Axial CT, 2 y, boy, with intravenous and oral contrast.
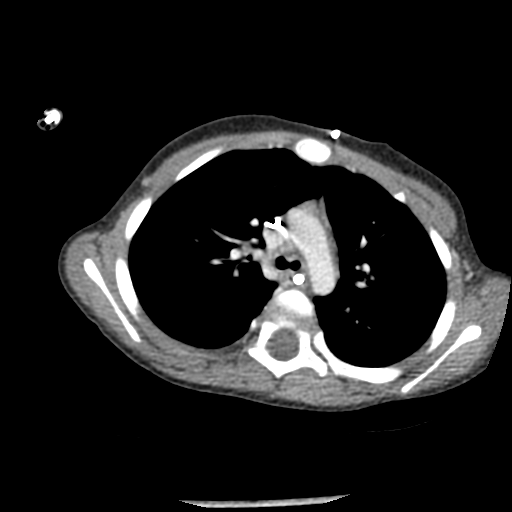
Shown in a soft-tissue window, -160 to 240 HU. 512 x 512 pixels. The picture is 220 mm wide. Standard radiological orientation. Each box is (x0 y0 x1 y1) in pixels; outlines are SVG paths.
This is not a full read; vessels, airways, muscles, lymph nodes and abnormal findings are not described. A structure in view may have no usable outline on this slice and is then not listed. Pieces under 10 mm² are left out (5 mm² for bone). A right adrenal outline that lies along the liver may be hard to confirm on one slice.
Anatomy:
- Right lung: outline M237 150L289 151L291 204L271 220L261 222L254 215L247 224L259 229L256 235L234 237L208 227L220 239L234 245L225 257H210L205 260L206 264H231V277L239 278L241 265L254 263L264 278L275 286L241 335L225 345L201 347L173 337L147 313L130 273V247L150 209L173 186L205 164Z
- Spinal canal: (267 328 299 361)
- Esophagus: (282 272 307 288)
- Thymus: (299 196 328 225)
- Left lung: outline M302 162L313 168L335 166L372 180L408 209L431 242L443 268L445 298L424 341L397 361L379 366L356 365L337 356L326 342L315 299L328 296L336 288L342 275L340 251L324 196L300 198Z with a hole M362 261L370 265L376 279L369 283V288L361 290L352 281L361 277L353 267Z
- Skeleton: outline M86 259H90L97 268L107 290L117 307L135 330L139 338L138 341H136L130 335L117 314L112 303L102 289L88 275L84 269V262Z; outline M118 259H121L125 263L129 274L131 285L136 298L135 314L130 311L124 302L117 286L115 269L116 262Z; (125 198 150 238); outline M213 150L219 151L211 158L187 174L178 179L176 178L184 168L200 156Z; outline M280 318L292 323V325H281L271 333L264 345V349L267 353L278 361L286 362L294 358L300 350V335L298 332H306L309 335L310 349L326 365V373L324 375H320L312 367L302 366L277 376L250 355L248 350L256 346L262 329V324L264 322L276 324Z; (252 321 256 327); (277 290 311 314); (296 139 329 162); outline M319 332H321L323 342L326 348L340 362L359 368L394 369L398 371L397 375L388 381L375 383L336 373L329 364L327 358L314 343V337Z; (396 194 403 200); outline M470 325H476L480 328V334L476 338L461 344L451 351L432 370L429 371L408 390L404 392L402 391V388L405 385L413 381L430 368L450 348L460 334Z; (430 230 451 267); outline M448 302H452L455 307L453 319L443 339L434 348L430 349L433 340V332L442 311Z
- Outer skin contour: outline M250 114L284 118L385 144L433 173L450 188L461 205L472 241L481 257L510 278L507 300L510 305L489 358L476 375L440 393L356 410L327 412L279 407L189 389L167 381L125 355L82 312L66 291L59 271L60 255L68 240L106 212L148 161L170 141L207 122Z